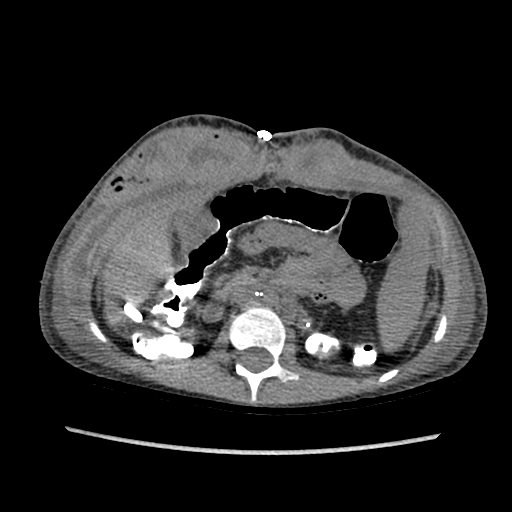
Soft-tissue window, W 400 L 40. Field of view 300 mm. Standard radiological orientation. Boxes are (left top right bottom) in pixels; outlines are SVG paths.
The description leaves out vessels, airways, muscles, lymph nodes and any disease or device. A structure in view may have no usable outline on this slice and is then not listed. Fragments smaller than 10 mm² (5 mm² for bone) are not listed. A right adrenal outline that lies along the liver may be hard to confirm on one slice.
Axial CT, 8-year-old girl.
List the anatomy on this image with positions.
| Structure | Location |
|---|---|
| Liver | outline M198 189L208 190L207 197L177 207L170 216V260L154 289L145 299L125 301L121 319L111 325L104 301L107 257L111 249L139 219L166 202Z |
| Large bowel | outline M244 182L300 186L348 200L362 191L381 193L387 197L391 208L397 243L384 260L365 264L351 257L337 242L341 221L334 230L324 234L280 219L264 218L247 223L230 235L228 252L205 275L199 293L179 328V336L194 346L192 355L187 358H143L132 348L131 337L135 327L144 319V308L160 290L170 271L185 262L187 250L217 226L209 209L210 200L227 188Z; (305 332 341 358); (352 342 377 365) |
| Duodenum | outline M227 284L230 286V288L225 300L221 316L215 320H206L202 316L203 307L215 296L222 287Z |
| Pancreas | (230 274 256 284) |
| Vertebral canal | (238 348 272 372) |
| Small bowel | outline M262 221L280 222L332 240L359 266L367 289L364 299L349 309L333 303L318 305L310 297L273 281L266 273L296 253L287 248L272 247L257 255L245 254L239 243L241 235Z |
| Spleen | outline M404 201L415 204L430 216L431 245L420 319L405 344L387 353L378 330L376 303L386 271L401 243L398 220L400 206Z |
| Bone | (91 324 105 340); outline M251 309H265L272 312L281 323L284 334L283 345L277 357V363L283 373L281 376L273 375L262 378L255 391L254 399L252 398V389L248 379L236 371V365L238 364L256 374L270 367L275 359L271 352L262 344L250 345L240 349L230 338L233 322Z; (380 370 397 381); (435 317 445 340) |
| Body surface (skin) | outline M190 114H213L236 120L254 128L257 135L265 140L277 132L302 128L336 130L388 156L432 188L459 219L485 283L487 319L471 358L456 373L415 389L352 403L304 409L240 407L151 391L96 377L62 359L48 344L38 314L42 274L55 240L86 195L125 152L159 124Z |